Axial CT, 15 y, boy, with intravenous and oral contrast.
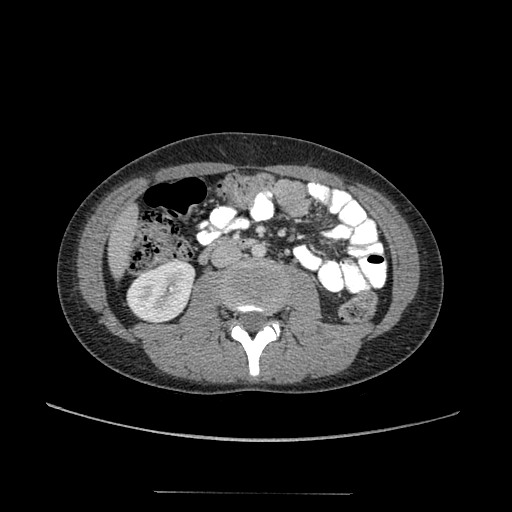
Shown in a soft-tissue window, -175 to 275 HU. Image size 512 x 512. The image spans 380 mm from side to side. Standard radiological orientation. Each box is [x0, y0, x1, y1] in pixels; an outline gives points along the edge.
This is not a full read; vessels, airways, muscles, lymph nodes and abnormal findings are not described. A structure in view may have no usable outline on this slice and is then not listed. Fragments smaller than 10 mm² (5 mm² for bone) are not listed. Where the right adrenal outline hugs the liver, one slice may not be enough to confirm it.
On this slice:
| Label | Position |
|---|---|
| Liver | [108, 202, 137, 280] |
| Duodenum | outline 220,238 255,239 256,241 248,247 240,247 232,244 220,245 212,251 205,264 199,262 198,258 200,254 208,246 |
| Small bowel | outline 282,178 341,188 363,205 377,224 377,238 385,251 386,277 379,290 331,291 319,282 313,270 306,269 299,262 293,248 301,244 326,260 338,261 350,243 319,234 339,222 315,200 304,218 289,216 275,206 271,217 252,221 246,230 229,231 206,243 198,242 194,225 206,218 217,205 226,204 236,212 248,211 260,193 269,193 |
| Large bowel | outline 188,176 205,178 208,183 206,200 193,208 186,219 180,221 181,233 193,250 193,258 171,258 139,273 130,273 126,266 138,230 143,191 155,182; [216, 172, 273, 210]; [338, 292, 377, 321] |
| Right kidney | outline 182,260 192,265 195,270 189,296 182,310 162,322 151,322 137,316 127,301 128,288 136,277 169,261 |
| Bone | outline 273,323 276,323 278,325 279,334 276,336 274,340 268,342 263,348 258,360 259,371 256,375 252,375 249,370 247,354 241,343 232,337 231,330 237,325 244,330 253,340 258,332 266,326 269,326 272,329; [238, 305, 261, 311] |
| Body surface (skin) | outline 220,132 285,136 341,152 379,173 415,207 437,245 443,291 432,328 409,356 383,373 359,383 316,393 242,391 192,394 154,387 121,375 99,361 80,342 64,315 57,281 60,245 73,215 98,185 135,159 178,140 |